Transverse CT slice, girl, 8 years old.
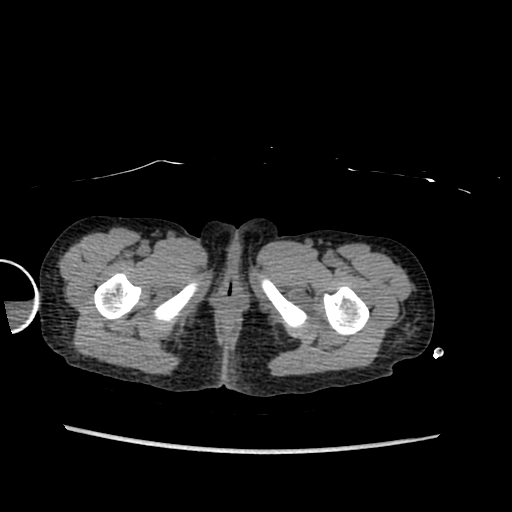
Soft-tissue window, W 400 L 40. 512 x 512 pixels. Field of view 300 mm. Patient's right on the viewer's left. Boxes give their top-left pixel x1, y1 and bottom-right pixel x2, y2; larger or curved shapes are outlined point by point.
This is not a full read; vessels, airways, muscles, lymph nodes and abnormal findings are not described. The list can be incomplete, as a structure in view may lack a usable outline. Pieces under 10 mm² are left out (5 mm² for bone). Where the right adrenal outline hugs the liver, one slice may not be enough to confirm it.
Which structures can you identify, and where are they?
[{"structure": "right proximal femur", "location": ["x1=95 y1=272 x2=141 y2=319"]},
{"structure": "left proximal femur", "location": ["x1=324 y1=286 x2=369 y2=335"]},
{"structure": "other bones", "location": ["outline [190, 284, 195, 285, 194, 290, 178, 312, 168, 320, 159, 319, 155, 314, 155, 311, 162, 304, 177, 295]", "outline [265, 280, 269, 281, 286, 300, 296, 306, 305, 314, 306, 317, 301, 324, 297, 326, 291, 326, 283, 318, 264, 290, 262, 284]"]},
{"structure": "skin surface", "location": ["outline [93, 216, 158, 218, 172, 222, 196, 237, 213, 222, 239, 227, 259, 219, 270, 222, 280, 236, 339, 230, 388, 238, 403, 245, 418, 260, 427, 277, 435, 311, 431, 344, 426, 351, 402, 361, 378, 379, 269, 397, 223, 388, 167, 391, 80, 369, 63, 359, 42, 336, 38, 312, 39, 270, 54, 241, 75, 222]"]}]